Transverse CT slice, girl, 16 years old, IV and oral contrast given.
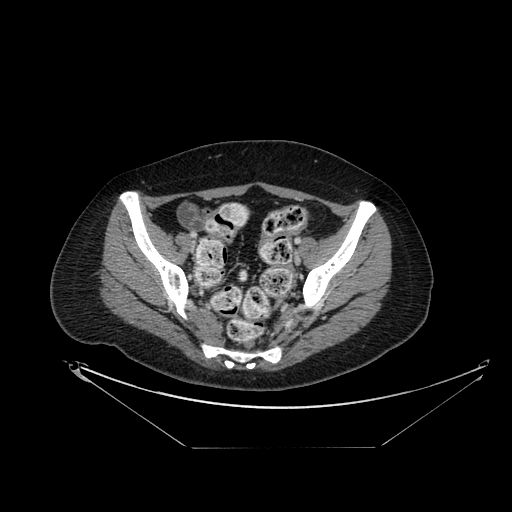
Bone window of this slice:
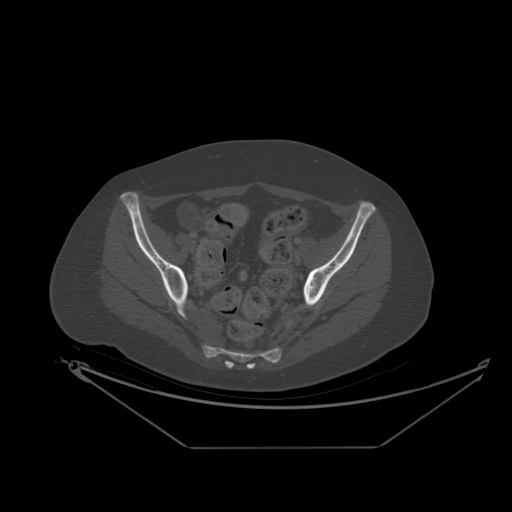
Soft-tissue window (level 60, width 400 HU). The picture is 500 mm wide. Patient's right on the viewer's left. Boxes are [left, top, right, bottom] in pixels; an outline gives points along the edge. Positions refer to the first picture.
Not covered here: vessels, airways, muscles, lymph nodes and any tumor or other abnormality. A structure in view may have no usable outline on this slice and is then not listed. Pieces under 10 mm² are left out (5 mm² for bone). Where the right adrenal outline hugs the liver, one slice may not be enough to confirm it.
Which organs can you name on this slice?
Small bowel, large bowel and rectum.
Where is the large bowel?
Outline 230,201 241,202 250,211 245,223 227,244 224,273 225,283 241,287 244,293 259,284 260,275 269,267 257,251 265,216 273,210 295,204 303,206 310,215 304,228 291,239 297,275 295,285 266,319 245,317 239,313 233,317 220,317 210,305 208,290 194,283 193,255 198,240 205,232 206,219 217,207; outline 241,269 244,269 247,274 246,279 242,282 238,281 237,279 238,272; area 78.5 cm².
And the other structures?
- Small bowel: outline 185,199 193,201 200,207 206,206 209,209 205,217 203,229 200,232 193,232 186,229 177,220 176,208 178,204; area 7.7 cm²
- Rectum: outline 234,318 259,320 263,323 265,327 264,332 262,335 255,339 249,346 237,343 231,339 226,332 227,322; area 8.0 cm²
- Bone: outline 126,192 134,192 137,194 145,229 157,252 164,259 179,267 184,273 188,285 186,302 182,308 185,317 178,313 176,304 168,296 164,288 157,268 146,257 137,244 128,211 120,198 120,196; outline 203,345 248,354 258,354 277,347 280,349 281,355 275,363 265,359 260,355 246,358 244,361 240,361 241,358 239,356 234,358 226,353 218,353 215,356 207,357 204,353 202,347; [225, 360, 233, 367]; [246, 363, 255, 368]; outline 360,202 371,203 375,207 375,210 364,224 351,257 330,278 325,291 319,300 313,305 308,306 303,295 303,287 306,278 311,270 325,263 340,248 353,223
- Body surface (skin): outline 233,140 289,140 315,146 375,176 400,197 421,234 433,272 427,317 409,339 367,365 337,377 303,387 259,392 187,383 154,371 109,345 77,341 61,328 50,305 50,278 70,229 99,190 128,170 198,146